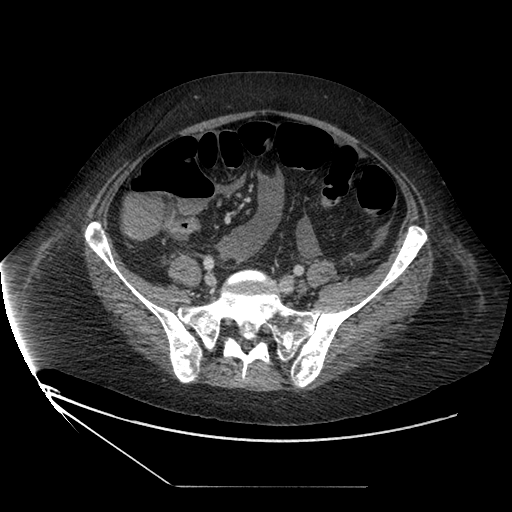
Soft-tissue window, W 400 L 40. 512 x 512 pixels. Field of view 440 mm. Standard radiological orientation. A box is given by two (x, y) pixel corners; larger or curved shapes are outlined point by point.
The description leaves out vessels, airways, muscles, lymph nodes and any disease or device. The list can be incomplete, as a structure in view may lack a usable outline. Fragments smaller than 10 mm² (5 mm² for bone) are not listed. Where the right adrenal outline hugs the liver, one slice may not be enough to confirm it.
Pediatric CT, axial slice, 16-year-old male, IV and oral contrast given.
Outlined structures:
[{"structure": "large bowel", "location": ["outline (184, 134) (197, 136) (195, 158) (213, 182) (214, 196) (200, 211) (190, 215) (180, 212) (175, 198) (164, 197) (158, 231) (140, 240) (127, 237) (121, 227) (120, 209) (129, 181) (136, 176) (149, 154)", "outline (282, 121) (315, 124) (329, 130) (335, 137) (335, 145) (325, 163) (311, 171) (301, 171) (283, 166) (278, 158) (274, 141) (276, 127)", "outline (343, 144) (349, 144) (357, 151) (359, 160) (356, 170) (359, 171) (368, 164) (374, 163) (391, 175) (397, 187) (397, 201) (392, 209) (380, 215) (372, 215) (363, 211) (356, 201) (353, 185) (333, 208) (324, 209) (322, 207) (320, 189) (324, 175) (332, 157)"]},
{"structure": "small bowel", "location": ["outline (169, 199) (174, 200) (176, 205) (176, 211) (181, 218) (195, 217) (199, 220) (201, 228) (197, 231) (194, 231) (185, 239) (175, 239) (167, 235) (163, 230) (163, 227) (166, 213) (166, 202)", "outline (258, 118) (270, 120) (274, 124) (271, 146) (264, 155) (255, 157) (247, 154) (244, 164) (235, 170) (228, 169) (221, 161) (212, 170) (207, 170) (203, 167) (199, 160) (198, 152) (201, 136) (205, 131) (231, 130) (246, 120)"]},
{"structure": "bone", "location": ["outline (93, 222) (99, 224) (113, 261) (125, 280) (148, 301) (174, 314) (184, 306) (205, 306) (214, 302) (221, 296) (224, 281) (245, 270) (257, 271) (263, 278) (255, 280) (254, 284) (250, 279) (236, 287) (228, 282) (225, 291) (234, 303) (240, 295) (273, 295) (275, 300) (297, 312) (345, 310) (364, 300) (384, 280) (411, 226) (422, 229) (426, 239) (393, 281) (338, 326) (319, 373) (306, 385) (298, 386) (292, 375) (292, 367) (300, 353) (298, 350) (291, 357) (282, 359) (275, 350) (276, 335) (267, 322) (257, 329) (253, 323) (250, 330) (253, 336) (247, 338) (242, 331) (244, 327) (231, 317) (223, 317) (219, 321) (218, 335) (211, 348) (204, 344) (190, 324) (184, 325) (197, 343) (201, 356) (194, 378) (181, 381) (174, 372) (168, 338) (158, 317) (86, 240) (86, 229)", "outline (228, 339) (233, 339) (242, 352) (245, 354) (248, 354) (258, 344) (263, 343) (267, 347) (269, 360) (266, 362) (262, 359) (257, 358) (251, 361) (247, 365) (245, 375) (243, 377) (242, 360) (235, 356) (226, 356) (223, 353) (225, 342)"]},
{"structure": "body surface (skin)", "location": ["outline (248, 71) (293, 72) (343, 84) (388, 111) (419, 142) (466, 220) (510, 282) (497, 339) (487, 362) (479, 370) (419, 399) (372, 415) (312, 427) (274, 429) (187, 417) (156, 409) (61, 373) (34, 373) (30, 369) (16, 342) (1, 298) (1, 258) (40, 221) (101, 142) (137, 108) (184, 82) (213, 74)"]}]